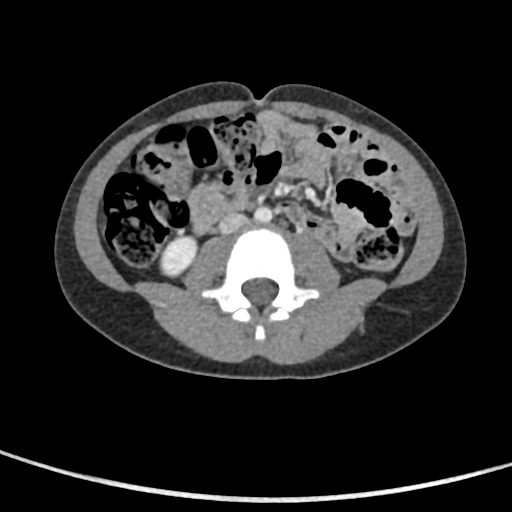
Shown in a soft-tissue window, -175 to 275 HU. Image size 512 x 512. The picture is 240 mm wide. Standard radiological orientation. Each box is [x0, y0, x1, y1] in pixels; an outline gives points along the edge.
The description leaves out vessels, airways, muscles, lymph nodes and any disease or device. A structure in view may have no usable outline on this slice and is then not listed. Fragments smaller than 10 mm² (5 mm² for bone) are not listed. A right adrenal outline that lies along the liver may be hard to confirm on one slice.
Axial CT, female aged 5, with contrast.
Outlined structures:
- Large intestine: outline 243,112 256,118 260,131 260,145 251,170 242,172 222,165 197,171 190,190 194,210 188,226 169,236 148,267 135,269 118,261 104,238 102,195 108,177 140,145 164,127; [354, 226, 405, 272]; 32.8 cm²
- Right kidney: [159, 235, 197, 278]; 2.7 cm²
- Small intestine: outline 262,110 273,110 289,117 344,122 371,135 393,157 405,176 416,210 415,232 407,237 391,224 364,233 356,239 350,260 340,261 307,231 289,220 278,206 280,202 297,201 314,214 327,218 331,213 336,181 331,178 321,188 306,179 295,178 276,183 249,207 227,213 208,230 196,233 192,229 196,211 194,186 222,170 244,175 252,173 263,144 258,117; 37.6 cm²
- Bones: outline 266,230 280,235 287,245 293,267 294,285 301,290 315,290 318,295 306,299 302,305 289,311 286,319 273,320 270,316 278,308 272,305 272,302 278,295 279,285 269,277 253,277 241,284 241,293 250,305 246,308 249,319 240,321 233,318 232,311 223,310 215,297 204,296 202,293 216,290 224,284 227,264 240,236 249,231; [256, 326, 264, 339]
- Skin surface: outline 209,82 232,82 255,92 289,84 330,90 383,116 427,154 453,197 465,241 463,286 455,305 441,323 392,355 351,371 308,379 259,380 199,375 153,363 113,343 76,313 60,286 54,257 58,217 75,175 96,147 129,118 171,94